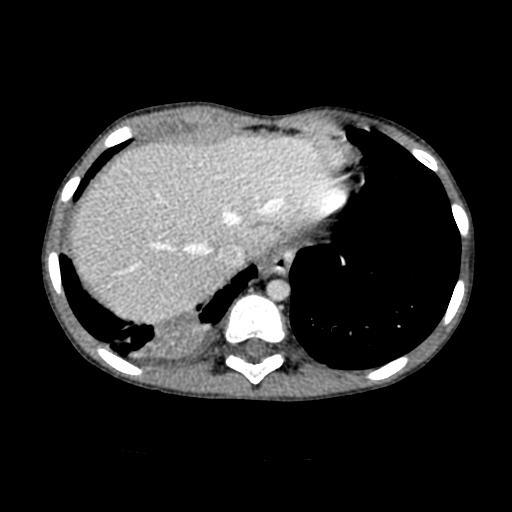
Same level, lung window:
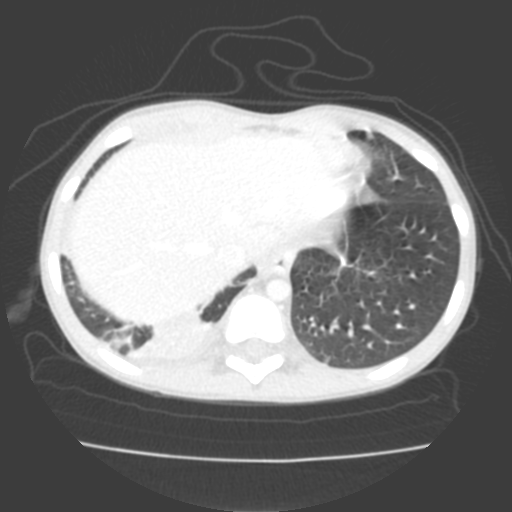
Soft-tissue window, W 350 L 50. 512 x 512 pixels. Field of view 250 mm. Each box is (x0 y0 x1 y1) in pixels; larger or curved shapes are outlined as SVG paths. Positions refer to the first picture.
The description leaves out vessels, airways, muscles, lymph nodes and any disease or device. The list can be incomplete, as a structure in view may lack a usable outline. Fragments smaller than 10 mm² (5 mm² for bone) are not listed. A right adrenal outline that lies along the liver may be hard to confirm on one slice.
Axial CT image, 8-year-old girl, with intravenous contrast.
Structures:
- Vertebral canal: (242 338 267 357)
- Right lung: outline M63 256L71 263L81 291L122 323L119 328L114 330L119 334L115 333L109 340H104L101 337L93 335L81 323L70 305L62 281L60 259Z; outline M112 148H116V150L81 188L80 186L86 177L87 172L92 167L93 164L107 150Z; (119 345 128 353); (127 326 151 347); outline M251 267L255 269L256 273L243 283L245 285L244 287L232 299L223 314L216 321H203L200 315L217 293L227 286H231L233 284L232 281L241 272Z
- Left lung: outline M350 130H364L369 134L380 132L429 169L443 187L459 233L457 278L447 306L435 326L408 351L378 365L359 369L332 367L313 357L298 340L290 320V269L301 250L314 246L326 248L338 257L341 267L346 265V258L338 250L335 240L345 223L344 214L349 204L357 200L364 189L370 169L368 156L348 138Z
- Esophagus: (268 249 293 276)
- Liver: outline M248 134L307 137L344 188V193L326 211L297 227L187 309L146 322L124 319L108 309L83 281L70 245L74 216L98 175L120 154L140 144L166 140L213 143Z
- Bone: (48 253 60 292); (62 177 79 200); outline M101 349L110 352L136 367L140 371L139 373L129 374L116 369L99 354V351Z; (105 127 131 146); (226 295 283 342); outline M274 355H279L281 357V364L268 372L257 383L251 382L243 373L234 369L226 363V360L230 356H233L241 359L246 363L255 365L260 364L266 358Z; (369 358 406 379); (413 150 437 169); (445 282 464 323); (452 205 468 234)
- Body surface (skin): outline M184 101L213 102L262 114H282L317 106L343 107L397 124L433 149L467 207L472 230V264L469 296L463 313L445 343L425 364L390 385L333 398L309 401L204 399L132 385L99 369L77 350L54 312L42 273L43 238L56 193L71 169L118 118L140 108Z